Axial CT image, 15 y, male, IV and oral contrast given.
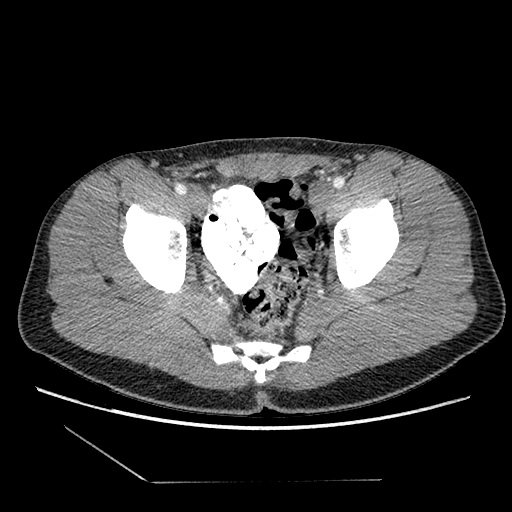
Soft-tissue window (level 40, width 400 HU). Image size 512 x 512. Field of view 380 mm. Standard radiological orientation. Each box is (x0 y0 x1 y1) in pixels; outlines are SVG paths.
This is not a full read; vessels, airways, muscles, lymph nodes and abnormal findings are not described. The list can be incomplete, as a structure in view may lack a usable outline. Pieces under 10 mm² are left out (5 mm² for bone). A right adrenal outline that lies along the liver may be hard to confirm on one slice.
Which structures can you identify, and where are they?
- Small intestine: outline M221 182L247 186L279 235L274 256L256 267L255 282L239 294L234 293L221 278L206 256L201 241L210 193L213 185Z
- Large intestine: outline M278 178H297L306 182L320 223L322 243L315 268L284 336L281 339L254 338L242 334L238 328L239 302L257 284V268L278 253L281 237L252 187L258 181Z
- Bones: outline M133 204H137L146 212L173 218L185 229V275L179 290L174 293H166L146 281L126 255L123 245L126 213Z with a hole M172 227L181 234L178 237L180 259L177 262H170L167 258L168 232Z; (212 345 236 363); outline M242 342H268L277 344L281 347L277 354L282 357L286 356L295 348L301 346H308L310 351L309 356L305 361L283 360L273 369H266L264 372V380L262 382H259L255 377L256 373L253 370L248 369L242 363V358L245 353L238 346V344Z with a hole M254 353H261L264 355H270L272 357L265 363L258 364L249 357Z; outline M383 199H386L393 209V219L399 235L397 245L391 257L370 281L349 289L341 282L336 268L334 228L350 210L369 206Z
- Skin surface: outline M281 136L389 146L420 158L455 180L475 208L503 293V318L495 336L440 375L379 403L328 415L308 417L264 411L238 419L182 413L126 397L42 357L25 343L18 326V307L38 232L52 204L74 182L99 165L125 154L213 140Z